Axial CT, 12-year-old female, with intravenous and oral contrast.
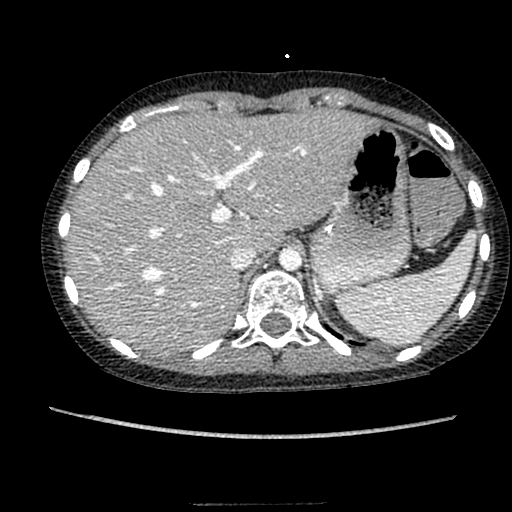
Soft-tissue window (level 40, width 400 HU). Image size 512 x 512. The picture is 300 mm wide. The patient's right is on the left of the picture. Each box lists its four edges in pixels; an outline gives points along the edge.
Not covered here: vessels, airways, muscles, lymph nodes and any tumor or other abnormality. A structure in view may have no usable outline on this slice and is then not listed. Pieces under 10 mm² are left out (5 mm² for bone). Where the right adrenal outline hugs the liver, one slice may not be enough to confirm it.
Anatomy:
| Structure | Location |
|---|---|
| Liver | outline (317, 108) (364, 114) (390, 122) (390, 125) (369, 129) (362, 135) (330, 209) (319, 219) (285, 232) (247, 268) (241, 278) (236, 311) (223, 334) (191, 351) (151, 354) (126, 345) (96, 322) (74, 281) (68, 240) (72, 210) (79, 190) (92, 165) (110, 145) (142, 124) (175, 114) (202, 112) (261, 116) (303, 113) |
| Spinal canal | left=260, top=313, right=290, bottom=335 |
| Stomach | outline (381, 128) (392, 129) (403, 144) (409, 255) (396, 271) (385, 277) (338, 291) (324, 291) (312, 273) (310, 236) (328, 219) (338, 203) (361, 140) |
| Spleen | outline (469, 229) (474, 229) (477, 237) (468, 275) (447, 310) (417, 341) (391, 344) (373, 339) (354, 328) (337, 309) (334, 300) (341, 292) (437, 266) (450, 255) |
| Large intestine | outline (413, 139) (443, 158) (452, 170) (465, 198) (465, 208) (451, 229) (437, 243) (422, 249) (414, 240) (410, 210) (407, 147) (409, 141) |
| Bones | left=59, top=214, right=69, bottom=235; left=64, top=277, right=77, bottom=302; left=74, top=160, right=89, bottom=180; left=111, top=339, right=134, bottom=357; left=121, top=117, right=134, bottom=131; left=194, top=341, right=218, bottom=359; outline (273, 271) (283, 272) (299, 283) (306, 314) (309, 317) (316, 314) (320, 325) (347, 346) (348, 354) (337, 352) (319, 332) (307, 325) (303, 327) (317, 339) (310, 345) (295, 340) (278, 347) (263, 341) (255, 341) (243, 347) (233, 345) (233, 342) (249, 329) (247, 325) (238, 327) (236, 318) (246, 317) (254, 280) with a hole (272, 310) (279, 311) (292, 324) (291, 328) (279, 338) (269, 336) (259, 326) (260, 320); left=398, top=347, right=419, bottom=360; outline (432, 125) (440, 128) (450, 137) (453, 143) (453, 146) (450, 149) (444, 147) (436, 140) (430, 131) (430, 126); left=460, top=292, right=475, bottom=316; left=468, top=182, right=481, bottom=206; left=480, top=236, right=489, bottom=259 |
| Skin surface | outline (214, 70) (244, 73) (335, 70) (375, 76) (398, 84) (424, 100) (463, 137) (495, 185) (510, 218) (511, 241) (510, 284) (495, 318) (470, 349) (424, 375) (388, 383) (311, 391) (190, 393) (158, 389) (117, 377) (101, 369) (80, 348) (54, 306) (40, 253) (42, 219) (56, 179) (88, 133) (125, 98) (167, 78) |